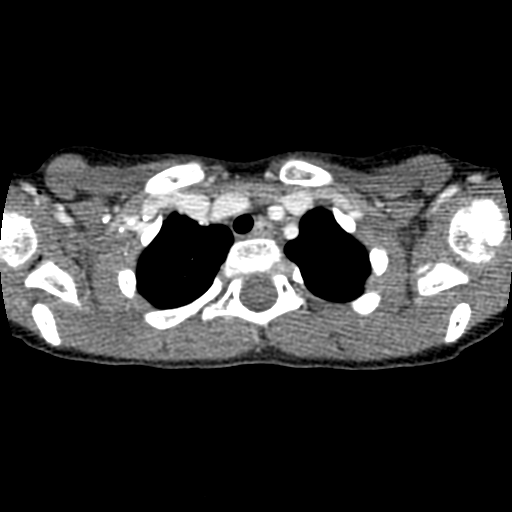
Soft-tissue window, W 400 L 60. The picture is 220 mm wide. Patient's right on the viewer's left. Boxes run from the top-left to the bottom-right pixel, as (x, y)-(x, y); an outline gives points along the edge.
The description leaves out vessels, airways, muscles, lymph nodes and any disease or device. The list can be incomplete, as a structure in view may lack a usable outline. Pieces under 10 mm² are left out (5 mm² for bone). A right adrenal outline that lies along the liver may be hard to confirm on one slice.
CT, axial slice, 5 y, male, IV and oral contrast given.
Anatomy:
[{"structure": "right lung", "location": ["outline (173, 214) (185, 217) (202, 228) (223, 226) (229, 231) (232, 240) (205, 291) (186, 303) (161, 307) (140, 291) (138, 267) (141, 257)"]},
{"structure": "vertebral canal", "location": ["(240, 277)-(275, 311)"]},
{"structure": "esophagus", "location": ["(254, 221)-(273, 234)"]},
{"structure": "left lung", "location": ["outline (316, 209) (326, 211) (362, 248) (367, 258) (368, 272) (361, 283) (360, 291) (349, 299) (329, 299) (314, 292) (307, 285) (299, 266) (286, 253) (286, 246) (300, 234) (303, 218)"]},
{"structure": "bone", "location": ["(0, 212)-(37, 267)", "outline (48, 261) (52, 262) (72, 279) (79, 305) (64, 301) (59, 296) (50, 293) (40, 287) (28, 287) (25, 284) (25, 280) (27, 277)", "outline (38, 303) (45, 305) (53, 316) (56, 331) (60, 339) (60, 342) (58, 344) (53, 344) (46, 340) (33, 318) (32, 308)", "(118, 269)-(135, 297)", "(140, 216)-(161, 245)", "(145, 164)-(203, 193)", "outline (216, 278) (221, 282) (221, 288) (218, 293) (194, 313) (189, 315) (180, 322) (173, 326) (159, 329) (146, 321) (145, 316) (150, 312) (172, 310) (191, 304) (201, 297) (212, 286)", "outline (276, 274) (285, 276) (295, 294) (303, 300) (297, 308) (281, 313) (265, 324) (256, 323) (236, 315) (217, 315) (207, 319) (202, 318) (204, 309) (216, 304) (223, 297) (231, 282) (237, 278) (241, 279) (238, 297) (243, 306) (256, 313) (269, 309) (278, 298) (277, 289) (273, 280) (273, 276)", "(225, 238)-(280, 276)", "(280, 161)-(331, 186)", "(293, 267)-(302, 283)", "(333, 208)-(355, 232)", "(353, 292)-(379, 314)", "(370, 248)-(388, 275)", "(418, 263)-(468, 295)", "(418, 265)-(428, 272)", "(445, 303)-(470, 341)", "outline (485, 199) (491, 200) (499, 209) (502, 215) (501, 218) (505, 222) (504, 235) (497, 245) (489, 245) (485, 241) (482, 243) (487, 253) (493, 253) (487, 261) (468, 261) (457, 253) (448, 241) (450, 224) (459, 210) (469, 207) (475, 200)"]},
{"structure": "body surface (skin)", "location": ["outline (407, 145) (433, 147) (488, 169) (497, 178) (510, 206) (507, 210) (511, 229) (511, 281) (507, 300) (510, 304) (490, 334) (450, 359) (428, 365) (375, 370) (263, 364) (164, 369) (89, 363) (51, 355) (30, 346) (16, 334) (1, 305) (1, 205) (19, 176) (62, 149) (91, 146) (122, 152) (183, 152) (246, 160) (296, 150) (367, 154)"]}]